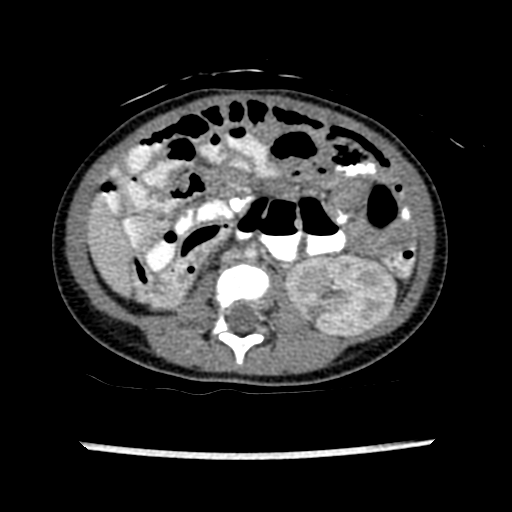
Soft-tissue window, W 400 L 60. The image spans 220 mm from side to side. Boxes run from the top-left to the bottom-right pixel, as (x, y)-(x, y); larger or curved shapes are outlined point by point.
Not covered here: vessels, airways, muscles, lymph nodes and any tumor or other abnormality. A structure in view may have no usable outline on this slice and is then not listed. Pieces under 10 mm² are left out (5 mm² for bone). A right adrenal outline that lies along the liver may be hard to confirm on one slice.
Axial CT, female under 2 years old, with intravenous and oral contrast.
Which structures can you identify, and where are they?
| Structure | Location |
|---|---|
| Spinal canal | (225, 305)-(256, 333) |
| Liver | outline (96, 194) (102, 197) (105, 208) (130, 245) (129, 293) (126, 296) (121, 295) (102, 276) (91, 255) (89, 212) (90, 205) |
| Small intestine | outline (234, 99) (266, 101) (340, 122) (369, 137) (389, 158) (401, 180) (417, 227) (416, 244) (375, 256) (322, 254) (298, 263) (281, 263) (272, 258) (262, 245) (241, 240) (230, 222) (210, 221) (186, 231) (175, 244) (167, 264) (159, 270) (151, 269) (133, 249) (122, 226) (106, 207) (100, 194) (100, 183) (124, 151) (165, 122) |
| Large intestine | outline (222, 223) (231, 225) (231, 232) (215, 250) (197, 280) (176, 306) (169, 309) (150, 309) (134, 298) (130, 263) (133, 256) (139, 256) (148, 270) (161, 270) (171, 262) (179, 242) (191, 229); (382, 248)-(416, 277) |
| Left kidney | outline (322, 256) (360, 258) (385, 270) (396, 287) (395, 301) (377, 324) (359, 333) (333, 336) (297, 309) (288, 295) (286, 277) (301, 262) |
| Bones | outline (221, 318) (226, 325) (226, 331) (239, 338) (244, 338) (251, 334) (260, 334) (263, 337) (263, 339) (259, 343) (253, 344) (246, 350) (243, 354) (241, 363) (237, 362) (234, 350) (219, 338) (218, 333) (214, 332) (216, 324); (217, 264)-(268, 306) |
| Skin surface | outline (202, 88) (287, 88) (328, 98) (384, 126) (425, 169) (445, 218) (445, 276) (437, 300) (425, 320) (390, 353) (354, 373) (313, 385) (256, 387) (204, 383) (157, 373) (117, 355) (91, 337) (72, 316) (58, 288) (52, 263) (54, 220) (70, 179) (84, 159) (127, 118) (147, 106) |